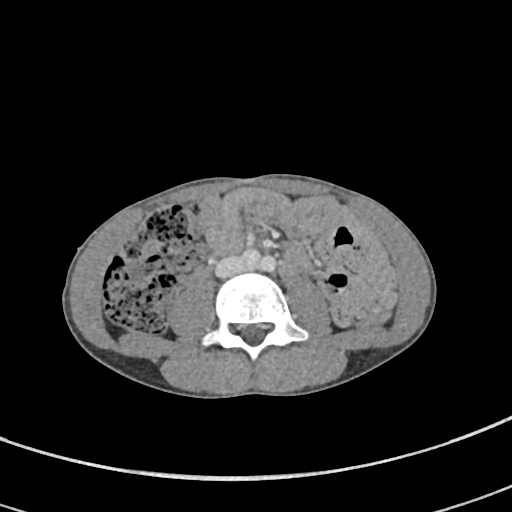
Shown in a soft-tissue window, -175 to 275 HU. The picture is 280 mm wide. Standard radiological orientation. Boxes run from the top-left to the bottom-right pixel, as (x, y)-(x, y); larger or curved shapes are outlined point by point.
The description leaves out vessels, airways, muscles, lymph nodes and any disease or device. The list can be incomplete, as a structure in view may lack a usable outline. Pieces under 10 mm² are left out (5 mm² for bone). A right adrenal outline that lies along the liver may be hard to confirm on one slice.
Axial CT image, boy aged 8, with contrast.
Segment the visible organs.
Large bowel at outline (190, 200) (196, 200) (200, 205) (195, 229) (209, 252) (187, 274) (183, 290) (169, 309) (167, 330) (161, 335) (149, 335) (114, 325) (104, 315) (100, 295) (102, 275) (108, 261) (146, 214) (167, 204); outline (388, 310) (392, 312) (392, 315) (389, 320) (382, 325) (374, 327) (357, 327) (355, 325) (356, 321) (365, 316); area 29.5 cm². Small bowel: outline (246, 186) (274, 190) (290, 199) (333, 194) (386, 248) (397, 281) (395, 304) (389, 309) (357, 317) (346, 327) (337, 326) (328, 300) (309, 275) (278, 274) (284, 233) (269, 223) (256, 223) (247, 230) (242, 253) (215, 256) (197, 228) (203, 209) (201, 202) (210, 196) (218, 194) (222, 197); area 43.1 cm². Bone: outline (241, 274) (258, 274) (272, 281) (285, 299) (293, 322) (307, 334) (305, 338) (282, 345) (268, 344) (255, 356) (241, 347) (225, 347) (216, 341) (206, 344) (205, 337) (220, 326) (216, 312) (218, 293) (226, 282) with a hole (231, 322) (270, 322) (274, 328) (257, 345) (250, 346) (229, 330) (228, 325). The body surface (skin) is at outline (266, 174) (308, 176) (368, 196) (390, 210) (413, 233) (433, 269) (435, 304) (429, 322) (411, 345) (378, 367) (320, 391) (301, 395) (245, 394) (208, 399) (169, 393) (129, 379) (97, 361) (76, 340) (64, 315) (64, 283) (77, 250) (103, 222) (135, 202) (186, 182) (220, 176) (247, 178).